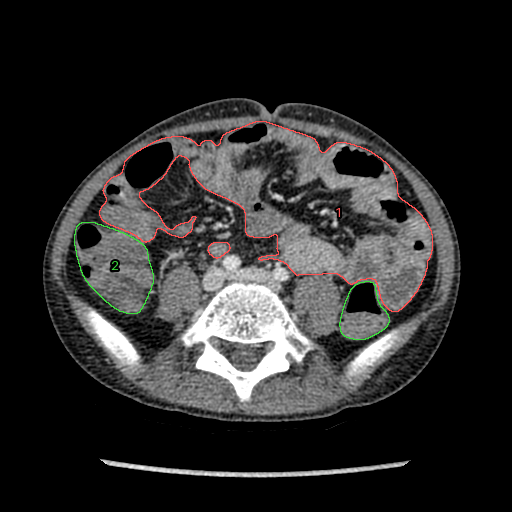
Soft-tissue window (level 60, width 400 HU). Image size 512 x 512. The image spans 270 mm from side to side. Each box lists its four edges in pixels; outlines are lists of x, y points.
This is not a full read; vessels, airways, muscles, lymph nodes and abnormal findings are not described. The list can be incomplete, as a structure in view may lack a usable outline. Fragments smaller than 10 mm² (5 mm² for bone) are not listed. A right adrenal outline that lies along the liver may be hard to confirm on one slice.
Transverse CT slice, boy aged 12, contrast-enhanced.
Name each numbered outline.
1: small intestine
2: large intestine
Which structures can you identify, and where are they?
Small intestine at outline (255, 121) (266, 121) (310, 136) (322, 152) (336, 142) (354, 144) (371, 151) (389, 165) (397, 181) (398, 195) (422, 215) (432, 234) (432, 250) (425, 275) (417, 291) (401, 309) (391, 311) (383, 304) (374, 279) (361, 279) (350, 284) (336, 273) (296, 275) (282, 261) (258, 259) (278, 253) (277, 236) (247, 235) (244, 210) (205, 189) (192, 174) (189, 161) (180, 155) (163, 177) (141, 191) (139, 196) (170, 229) (195, 216) (190, 232) (178, 237) (158, 228) (154, 237) (145, 242) (101, 219) (99, 210) (106, 200) (102, 190) (104, 185) (122, 171) (124, 161) (136, 151) (171, 136) (183, 136) (198, 145) (204, 140) (211, 140) (217, 145) (226, 132); left=207, top=242, right=230, bottom=258. The large intestine is at outline (81, 222) (95, 222) (123, 232) (147, 249) (153, 283) (139, 312) (119, 311) (85, 280) (74, 245) (75, 229); left=339, top=281, right=389, bottom=339. The skeleton is at outline (90, 312) (94, 312) (100, 316) (128, 341) (137, 355) (137, 358) (132, 363) (128, 363) (125, 357) (118, 357) (104, 344) (90, 320); outline (233, 283) (268, 288) (277, 296) (309, 346) (299, 361) (287, 352) (288, 368) (259, 380) (249, 397) (243, 400) (227, 378) (196, 367) (205, 343) (195, 341) (187, 345) (183, 339) (216, 295) with a hole (211, 335) (245, 343) (273, 340) (275, 345) (254, 370) (241, 372) (208, 343); outline (388, 334) (392, 334) (394, 336) (390, 338) (392, 342) (391, 344) (370, 364) (358, 366) (354, 371) (352, 363) (360, 354) (373, 343). Outer skin contour at outline (226, 98) (244, 98) (267, 106) (313, 104) (348, 116) (371, 129) (401, 153) (428, 180) (444, 203) (455, 229) (460, 260) (459, 286) (451, 319) (426, 366) (407, 385) (387, 398) (329, 417) (301, 422) (231, 423) (193, 417) (143, 405) (109, 389) (73, 359) (56, 333) (44, 295) (43, 260) (50, 232) (70, 195) (102, 161) (158, 122) (194, 106).